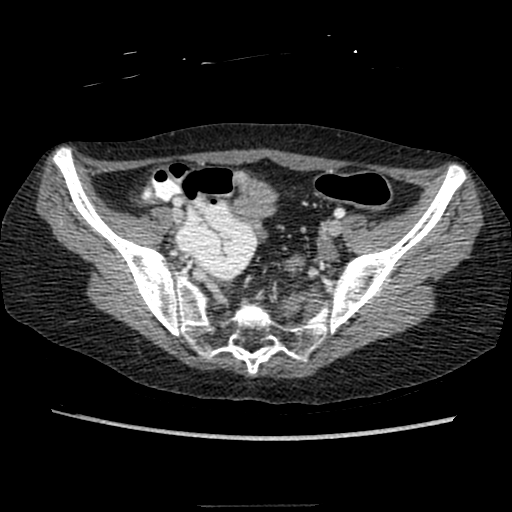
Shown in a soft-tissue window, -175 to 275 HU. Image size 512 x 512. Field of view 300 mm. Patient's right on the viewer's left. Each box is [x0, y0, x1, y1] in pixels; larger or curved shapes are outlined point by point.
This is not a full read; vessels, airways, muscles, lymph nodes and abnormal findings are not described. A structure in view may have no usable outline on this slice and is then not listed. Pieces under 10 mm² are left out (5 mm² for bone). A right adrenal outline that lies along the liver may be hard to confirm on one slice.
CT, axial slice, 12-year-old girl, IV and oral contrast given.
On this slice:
Small intestine at outline 173,162 242,168 267,184 275,194 265,234 245,268 227,281 208,275 175,246 174,237 186,215 182,197 172,196 149,207 138,202 136,191 148,171 154,166. Large intestine: [284, 254, 306, 274]; [313, 170, 392, 210]; [317, 217, 338, 260]. The bones are at outline 63,148 70,151 82,189 100,219 121,238 155,250 162,256 161,261 167,267 173,282 177,329 183,323 177,291 179,276 183,276 197,288 204,298 207,325 187,324 185,327 189,329 175,335 153,314 138,291 122,255 77,210 65,178 53,159; outline 233,335 236,336 231,340 232,344 234,346 242,348 250,354 253,354 264,347 272,348 276,343 273,339 268,336 273,336 281,346 289,352 292,352 299,356 299,358 289,355 285,351 280,349 272,353 265,361 260,362 257,366 257,370 254,373 251,373 248,371 246,362 243,359 237,358 231,351 219,351 211,356 210,355 214,350 223,347 228,347 230,338; [233, 305, 270, 325]; outline 324,308 327,309 327,312 325,320 321,323 324,324 326,331 316,333 316,328 314,329 312,327 305,327; outline 451,166 459,167 465,178 452,194 435,225 395,262 386,277 389,281 382,282 379,293 372,296 332,332 330,320 334,292 348,264 365,253 389,249 407,234 430,206. The skin surface is at outline 223,122 327,126 404,146 443,152 468,164 510,218 510,299 493,344 466,365 405,389 328,405 279,405 254,400 198,399 146,387 86,355 43,337 10,313 1,300 1,215 46,152 74,140 133,141 172,130.